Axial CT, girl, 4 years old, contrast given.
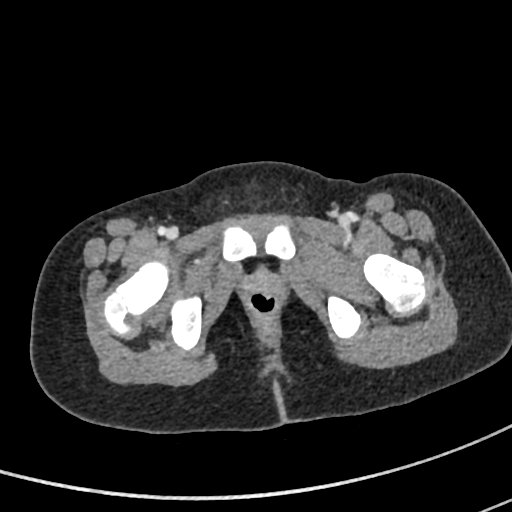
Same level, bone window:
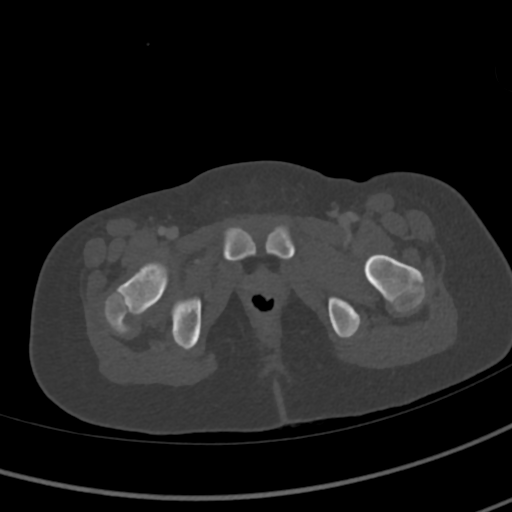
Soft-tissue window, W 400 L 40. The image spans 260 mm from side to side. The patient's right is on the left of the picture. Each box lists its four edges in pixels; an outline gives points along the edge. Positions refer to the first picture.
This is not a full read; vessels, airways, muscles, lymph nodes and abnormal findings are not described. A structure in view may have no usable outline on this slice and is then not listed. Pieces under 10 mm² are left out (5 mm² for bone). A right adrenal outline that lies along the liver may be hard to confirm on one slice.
Outlined structures:
| Label | Position |
|---|---|
| Rectum | left=248, top=293, right=277, bottom=315; area 1.5 cm² |
| Upper right femur | outline (153, 260) (161, 263) (166, 268) (168, 274) (167, 287) (162, 297) (141, 314) (132, 315) (125, 328) (118, 329) (112, 326) (107, 321) (104, 313) (107, 297) (137, 269); area 6.7 cm² |
| Upper left femur | outline (374, 253) (388, 254) (422, 272) (425, 281) (425, 298) (420, 306) (410, 312) (400, 313) (369, 283) (364, 276) (363, 268) (366, 259); area 6.6 cm² |
| Remaining bones | left=171, top=297, right=201, bottom=349; left=223, top=227, right=255, bottom=261; left=265, top=226, right=295, bottom=259; left=328, top=296, right=360, bottom=337 |
| Body surface (skin) | outline (265, 161) (294, 164) (348, 180) (414, 173) (439, 180) (455, 190) (510, 260) (510, 355) (464, 381) (404, 405) (266, 431) (180, 435) (137, 433) (94, 425) (57, 405) (38, 383) (30, 360) (34, 294) (44, 262) (55, 244) (86, 218) (117, 204) (177, 186) (215, 168) |